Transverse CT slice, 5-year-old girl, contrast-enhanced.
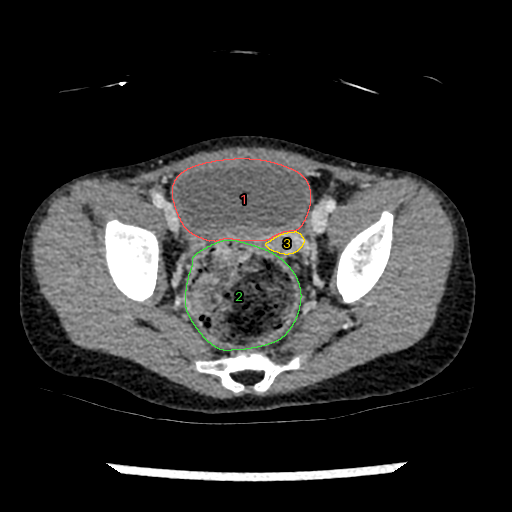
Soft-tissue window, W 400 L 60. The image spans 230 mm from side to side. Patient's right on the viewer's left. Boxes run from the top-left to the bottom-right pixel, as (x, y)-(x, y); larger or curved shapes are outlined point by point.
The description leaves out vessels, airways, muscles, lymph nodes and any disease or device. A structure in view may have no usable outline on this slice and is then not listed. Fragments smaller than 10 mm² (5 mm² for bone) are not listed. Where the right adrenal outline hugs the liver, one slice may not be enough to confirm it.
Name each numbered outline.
1: urinary bladder
2: rectum
3: uterus and cervix
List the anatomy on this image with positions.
Urinary bladder at outline (234, 158) (281, 164) (306, 179) (310, 205) (298, 229) (284, 231) (266, 240) (224, 238) (209, 241) (183, 226) (172, 199) (172, 185) (176, 177) (198, 164). Rectum at outline (222, 240) (236, 240) (268, 250) (281, 258) (295, 274) (301, 294) (299, 310) (292, 326) (280, 339) (257, 347) (223, 350) (208, 342) (191, 321) (185, 307) (185, 290) (192, 257). The uterus and cervix are at (265, 231)-(304, 254). Bones at outline (112, 220) (151, 232) (157, 241) (156, 282) (151, 295) (142, 301) (134, 300) (122, 292) (109, 271) (106, 260) (105, 230) (107, 223); outline (242, 354) (247, 357) (251, 354) (260, 354) (274, 365) (280, 367) (286, 366) (295, 358) (299, 358) (299, 366) (294, 369) (282, 370) (276, 375) (268, 388) (264, 391) (258, 391) (254, 388) (255, 385) (264, 378) (265, 371) (263, 369) (246, 368) (231, 371) (229, 373) (231, 379) (243, 386) (243, 389) (238, 392) (225, 387) (218, 375) (199, 371) (196, 368) (196, 362) (198, 361) (215, 362) (227, 358) (234, 358); outline (384, 211) (393, 216) (392, 239) (387, 263) (377, 281) (365, 294) (352, 302) (346, 302) (336, 284) (337, 269) (342, 252) (352, 239) (377, 222). Skin surface: outline (227, 136) (276, 138) (349, 160) (404, 170) (428, 180) (450, 199) (467, 232) (475, 293) (465, 340) (444, 369) (415, 388) (383, 397) (254, 413) (205, 415) (161, 407) (108, 383) (66, 375) (42, 360) (26, 335) (19, 303) (22, 243) (38, 207) (59, 187) (85, 174) (144, 161) (191, 144).